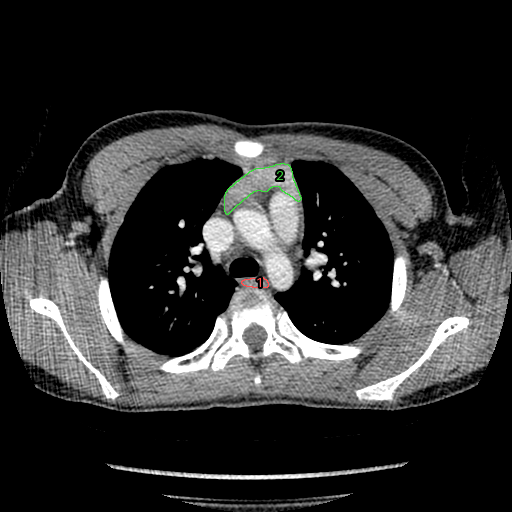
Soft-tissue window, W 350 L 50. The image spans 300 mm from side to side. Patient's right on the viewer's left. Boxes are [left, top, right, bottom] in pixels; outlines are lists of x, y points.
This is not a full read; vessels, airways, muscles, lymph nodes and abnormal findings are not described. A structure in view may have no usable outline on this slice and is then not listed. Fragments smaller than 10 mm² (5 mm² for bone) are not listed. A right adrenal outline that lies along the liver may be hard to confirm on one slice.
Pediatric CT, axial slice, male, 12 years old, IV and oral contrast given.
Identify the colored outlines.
1: esophagus
2: thymus
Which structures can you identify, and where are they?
Vertebral canal: outline 252,324 258,324 266,331 265,341 260,347 256,349 247,345 242,338 242,334 245,329. The right lung is at outline 196,160 219,160 238,168 240,173 225,188 203,222 201,238 184,249 188,253 187,262 175,277 176,288 168,289 166,293 182,299 188,288 187,275 199,278 204,272 200,257 204,253 211,266 220,269 235,284 227,305 215,316 205,339 185,351 162,353 137,341 123,327 110,286 110,256 126,215 142,189 164,168 with a hole 181,217 186,221 182,230 177,226 with a hole 174,316 177,319 168,334 167,327. The left lung is at outline 296,162 320,162 337,169 370,206 391,246 391,288 387,305 377,320 349,341 329,343 306,335 294,324 276,297 287,292 303,270 311,275 314,282 324,277 333,288 345,289 348,285 339,279 335,267 327,266 330,258 324,251 323,239 318,239 307,252 304,248 306,215 302,192 292,168. Thymus at outline 280,163 288,164 290,166 293,179 301,197 299,201 282,191 278,186 273,186 267,191 254,191 228,214 225,213 224,195 230,186 255,168 263,168. Esophagus: [241, 277, 268, 287]. Bone: outline 40,297 54,303 60,313 65,330 73,344 85,360 105,378 117,394 115,397 112,398 106,396 99,379 78,357 57,322 51,317 41,314 32,309 29,303 30,300; outline 104,280 107,283 109,289 113,309 120,328 120,341 112,335 105,324 101,314 98,293 100,284; outline 247,294 265,298 270,305 275,332 292,345 296,344 280,332 278,314 285,313 295,328 311,340 329,345 351,346 359,352 350,358 331,360 306,357 297,345 300,359 295,362 275,351 264,355 263,345 267,332 262,325 253,321 242,333 242,339 248,348 247,357 234,354 222,368 215,370 211,366 213,356 206,368 179,373 162,368 166,362 199,348 211,337 218,319 221,318 227,335 216,348 217,352 232,336 232,302; outline 238,142 252,142 259,144 261,146 261,151 257,155 252,157 242,155 238,153 235,148; outline 456,316 467,318 467,326 447,336 435,348 428,358 396,386 391,393 391,398 369,399 364,397 370,395 368,392 364,392 361,397 357,395 356,392 358,390 397,376 407,370 424,354 430,345 438,327 446,319; outline 399,258 401,258 404,261 406,286 401,303 397,309 394,310 392,308 393,274 395,262. Body surface (skin) at outline 152,110 204,112 250,124 333,122 378,130 419,151 435,168 454,203 459,203 463,197 461,163 466,142 471,135 478,136 491,157 510,212 511,239 510,299 495,345 478,380 469,389 447,399 391,411 261,405 130,413 65,401 43,391 33,380 20,355 1,299 1,219 13,207 52,193 61,183 77,150 97,129 123,116.